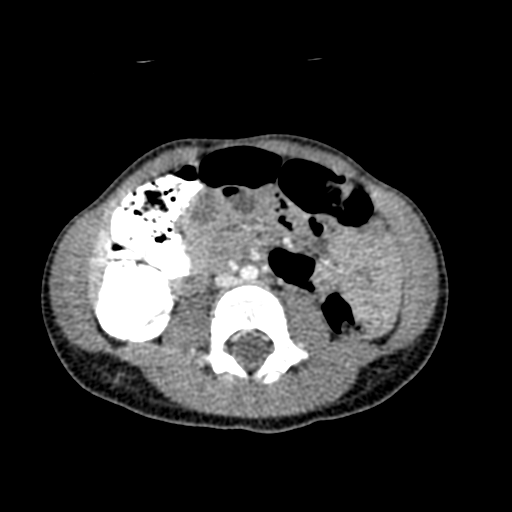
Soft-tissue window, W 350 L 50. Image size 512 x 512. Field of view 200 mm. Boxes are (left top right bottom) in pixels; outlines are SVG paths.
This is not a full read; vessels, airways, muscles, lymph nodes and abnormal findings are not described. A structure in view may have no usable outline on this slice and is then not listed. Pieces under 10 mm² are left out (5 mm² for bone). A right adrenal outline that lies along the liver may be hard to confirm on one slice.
Axial CT, male, younger than 2 years, IV and oral contrast given.
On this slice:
[{"structure": "liver", "location": ["outline M114 197H116L117 199L109 217L105 266L97 294L95 307L92 308L89 303L87 293L88 267L100 224L110 202Z"], "area": "area 2.0 cm²"},
{"structure": "large bowel", "location": ["outline M237 144L260 146L278 152L286 159L308 157L347 174L372 195L377 208L373 219L362 229H345L327 214L304 213L273 184L255 190L238 185H223L217 190L203 187L189 197L187 206H180L181 211L173 225L174 231L183 236L178 245L187 255L189 270L187 276L166 279L172 311L165 327L158 336L144 341L113 337L100 324L96 307L108 263L116 208L144 182L212 149Z", "(318 285 371 341)"], "area": "area 32.8 cm²"},
{"structure": "small bowel", "location": ["outline M226 187L249 194L273 187L304 217L325 216L336 228L352 234L366 231L377 217L382 218L395 236L401 254V296L392 328L375 336L374 326L366 313L336 282L313 298L279 285L267 263L253 264L241 257H230L227 260L228 271L210 276L212 289L189 296L178 295L171 281L187 279L191 272L190 254L182 246L185 234L177 229L179 217L201 191L219 193Z"], "area": "area 27.3 cm²"},
{"structure": "bone", "location": ["outline M243 285L260 287L277 299L283 311L289 339L307 354L268 383L264 381L266 374L260 377L257 374L274 351V342L256 327L236 330L223 343L222 350L244 371V377L227 371L216 373L206 358L211 352V323L217 303L226 292Z"]},
{"structure": "body surface (skin)", "location": ["outline M266 132H288L291 136L318 142L344 154L403 193L423 213L439 242L448 281L445 320L426 363L401 389L369 409L272 433L168 423L120 407L86 390L58 358L42 314L44 267L59 233L131 163L162 144L188 139L189 136L240 137Z"]}]